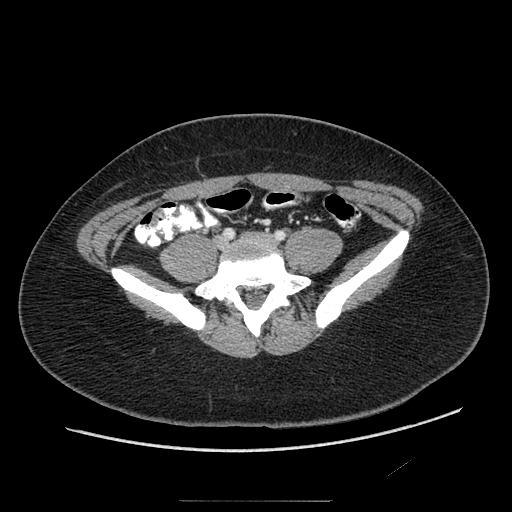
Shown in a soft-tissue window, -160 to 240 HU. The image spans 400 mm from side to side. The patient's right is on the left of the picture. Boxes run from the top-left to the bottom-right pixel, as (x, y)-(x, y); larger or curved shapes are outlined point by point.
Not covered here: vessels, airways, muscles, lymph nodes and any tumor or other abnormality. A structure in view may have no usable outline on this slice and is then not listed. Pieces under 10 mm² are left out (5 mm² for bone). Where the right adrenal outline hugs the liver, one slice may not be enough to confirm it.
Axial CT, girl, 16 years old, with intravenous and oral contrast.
Anatomy:
| Label | Position |
|---|---|
| Large intestine | (134, 208)-(161, 248); (204, 187)-(253, 213); (262, 190)-(310, 210); (322, 193)-(360, 231); 20.9 cm² |
| Small intestine | (159, 200)-(220, 241); 10.0 cm² |
| Bones | outline (113, 269) (123, 270) (157, 290) (167, 293) (181, 294) (191, 305) (203, 313) (205, 320) (203, 326) (199, 329) (190, 327) (180, 321) (171, 312) (151, 300) (125, 289) (113, 276); outline (273, 253) (283, 260) (284, 269) (289, 274) (306, 277) (310, 282) (288, 294) (286, 296) (288, 303) (279, 305) (268, 314) (257, 336) (248, 328) (242, 312) (231, 300) (226, 297) (220, 300) (215, 296) (208, 299) (196, 292) (198, 286) (217, 273) (223, 261) (254, 261) with a hole (267, 283) (274, 287) (262, 306) (258, 310) (248, 309) (236, 288); outline (401, 231) (405, 231) (408, 234) (408, 240) (402, 252) (385, 267) (362, 282) (346, 298) (336, 318) (323, 327) (319, 326) (316, 322) (316, 310) (326, 294) (363, 269) |
| Skin surface | outline (258, 113) (312, 118) (374, 138) (413, 160) (447, 190) (473, 225) (487, 260) (489, 300) (483, 330) (474, 348) (454, 369) (400, 405) (360, 419) (311, 427) (187, 427) (158, 423) (109, 409) (63, 385) (43, 368) (30, 351) (18, 314) (20, 284) (26, 262) (54, 215) (100, 169) (152, 134) (199, 118) |